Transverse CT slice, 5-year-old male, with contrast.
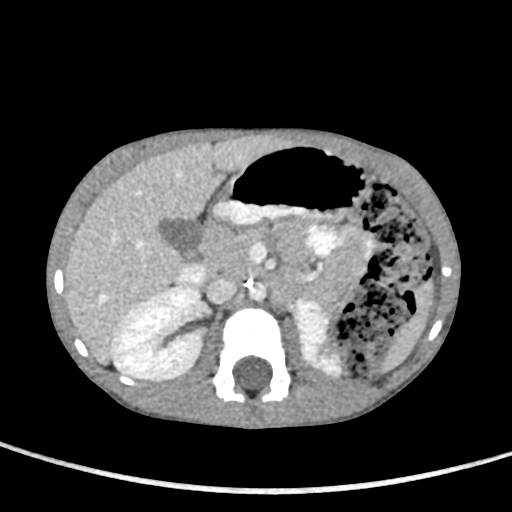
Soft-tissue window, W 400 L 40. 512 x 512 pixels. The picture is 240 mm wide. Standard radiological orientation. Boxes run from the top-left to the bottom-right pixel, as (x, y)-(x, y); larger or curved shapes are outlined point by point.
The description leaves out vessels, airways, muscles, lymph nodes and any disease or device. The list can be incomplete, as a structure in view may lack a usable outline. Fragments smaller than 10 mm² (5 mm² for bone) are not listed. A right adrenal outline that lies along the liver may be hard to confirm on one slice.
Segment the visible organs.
Vertebral canal at (233, 356)-(272, 390). Liver at outline (254, 134) (281, 136) (297, 142) (264, 151) (227, 175) (208, 197) (198, 216) (162, 215) (156, 220) (156, 233) (182, 260) (173, 272) (170, 287) (143, 299) (120, 319) (113, 332) (110, 361) (103, 365) (78, 333) (66, 307) (63, 291) (70, 249) (86, 211) (103, 188) (141, 160) (198, 142). Gallbladder at (156, 217)-(203, 258). Spleen: outline (424, 311) (426, 311) (428, 314) (427, 321) (418, 340) (409, 354) (401, 362) (381, 373) (384, 362) (398, 337) (410, 322) (416, 316). Stomach at outline (295, 144) (329, 148) (369, 170) (365, 192) (350, 213) (333, 220) (293, 217) (263, 220) (250, 227) (230, 225) (208, 216) (209, 205) (231, 175) (266, 152). Pancreas: outline (262, 226) (268, 228) (267, 235) (254, 242) (248, 251) (249, 260) (260, 266) (259, 274) (248, 277) (239, 284) (226, 277) (212, 278) (210, 276) (210, 263) (217, 250) (240, 232). Duodenum at outline (207, 218) (232, 226) (235, 228) (236, 233) (220, 245) (213, 253) (208, 265) (209, 278) (203, 288) (190, 283) (175, 285) (174, 274) (178, 267) (185, 260) (193, 259) (202, 249) (204, 243) (203, 223). The small bowel is at outline (285, 219) (346, 221) (373, 240) (363, 272) (325, 331) (325, 339) (341, 362) (340, 378) (305, 364) (292, 316) (275, 310) (268, 300) (265, 275) (273, 272) (280, 262) (279, 255) (270, 246) (270, 236) (275, 223); (416, 280)-(435, 313). Large bowel: outline (372, 176) (395, 186) (421, 218) (430, 238) (434, 273) (415, 289) (416, 312) (387, 351) (378, 379) (351, 382) (327, 338) (327, 331) (365, 272) (374, 251) (373, 237) (350, 218) (363, 199). Right kidney: outline (186, 285) (198, 290) (199, 300) (187, 315) (163, 333) (160, 344) (163, 348) (178, 336) (206, 327) (201, 349) (190, 370) (161, 381) (136, 379) (118, 371) (112, 361) (112, 343) (123, 317) (147, 298). Bone: (54, 270)-(62, 292); (75, 339)-(87, 356); (122, 378)-(131, 383); outline (248, 308) (266, 312) (275, 320) (279, 328) (279, 340) (289, 376) (287, 394) (280, 400) (262, 399) (271, 391) (273, 370) (265, 358) (254, 354) (241, 357) (232, 367) (234, 380) (232, 389) (236, 394) (242, 395) (243, 401) (225, 401) (216, 393) (213, 379) (218, 372) (220, 355) (225, 346) (223, 336) (226, 322) (236, 312); (429, 321)-(441, 339). Body surface (skin): outline (207, 127) (292, 127) (347, 136) (391, 152) (408, 162) (438, 197) (453, 229) (460, 259) (459, 293) (453, 319) (443, 343) (427, 366) (399, 392) (369, 412) (326, 425) (259, 430) (148, 417) (126, 408) (99, 388) (78, 367) (60, 340) (48, 307) (46, 262) (56, 222) (74, 188) (99, 160) (124, 144) (163, 132).